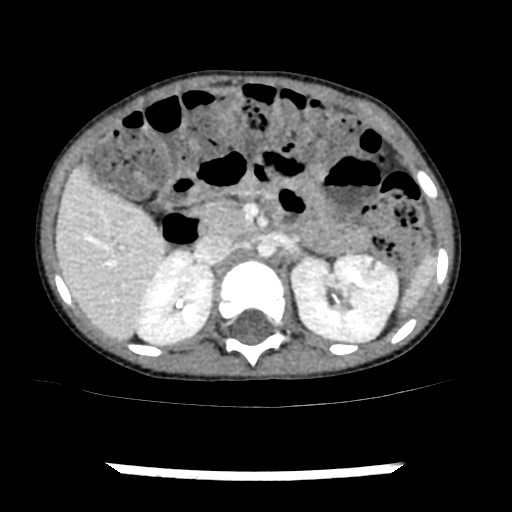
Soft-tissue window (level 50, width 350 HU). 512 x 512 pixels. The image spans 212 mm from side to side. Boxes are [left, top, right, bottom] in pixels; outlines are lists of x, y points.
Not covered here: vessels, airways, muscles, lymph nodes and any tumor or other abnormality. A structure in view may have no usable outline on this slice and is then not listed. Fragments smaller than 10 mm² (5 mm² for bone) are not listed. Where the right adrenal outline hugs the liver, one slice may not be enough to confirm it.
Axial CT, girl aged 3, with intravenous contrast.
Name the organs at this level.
Spinal canal, liver, spleen, pancreas, duodenum, small intestine, large intestine, right kidney and left kidney.
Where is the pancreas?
At [198, 205, 253, 236].
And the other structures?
Spinal canal: [231, 308, 271, 345]
Liver: outline 75,168 81,168 107,192 142,210 157,228 164,244 163,255 141,291 133,333 127,339 112,337 91,321 68,288 58,263 55,243 58,212 66,182
Spleen: outline 430,254 435,254 437,257 436,268 433,277 421,300 413,311 406,318 400,320 397,317 397,309 404,289 417,266
Duodenum: [159, 209, 204, 249]
Small intestine: outline 232,150 250,161 257,160 262,152 272,150 322,171 347,155 379,164 382,176 377,188 356,209 356,216 370,230 366,248 334,256 312,251 286,232 273,229 268,214 252,198 216,197 163,210 149,207 149,203 174,178 191,175 200,162
Large intestine: outline 248,82 287,86 361,118 382,135 385,163 344,153 323,168 272,148 261,149 253,159 234,148 199,160 190,173 171,178 151,201 132,201 121,197 96,182 84,168 81,160 83,149 128,111 182,90; outline 394,165 409,171 419,184 432,233 429,252 403,278 389,262 372,251 369,246 372,229 358,215 362,204 380,188 385,173
Right kidney: outline 177,251 185,251 211,268 212,303 209,315 201,330 188,339 168,344 150,343 142,339 136,330 140,302 156,269 166,257
Left kidney: outline 349,254 364,254 380,260 398,280 397,297 382,330 366,342 334,341 307,329 299,315 290,279 293,267 300,261 310,260 318,264 330,303 345,308 347,292 336,274 334,263
Skeleton: [55, 276, 70, 303]; [129, 345, 160, 356]; outline 249,261 263,264 273,272 279,281 284,305 278,322 256,307 247,307 229,318 224,317 219,309 222,300 220,293 222,283 226,276 240,264; outline 277,333 284,338 279,345 276,348 269,347 262,351 253,364 240,351 234,349 228,351 226,349 226,342 230,338 235,339 240,343 248,346 255,346; [330, 344, 357, 354]; [391, 319, 415, 342]; [417, 172, 436, 196]; [436, 249, 448, 283]
Outer skin contour: outline 208,70 296,74 353,88 385,104 420,141 453,201 460,229 461,257 455,287 445,310 432,329 408,351 375,367 331,377 181,381 151,377 108,359 81,340 59,316 42,284 35,254 38,203 57,156 84,125 104,110 166,80